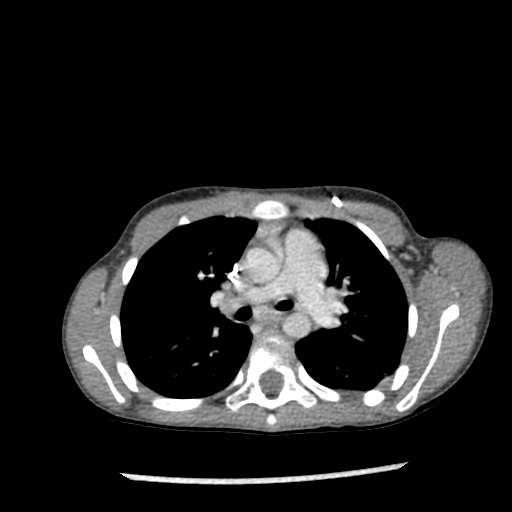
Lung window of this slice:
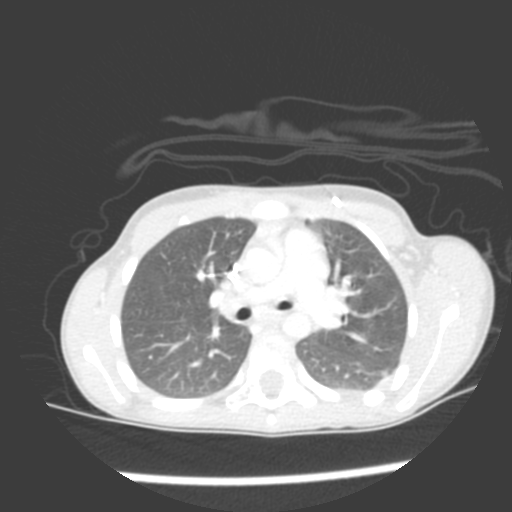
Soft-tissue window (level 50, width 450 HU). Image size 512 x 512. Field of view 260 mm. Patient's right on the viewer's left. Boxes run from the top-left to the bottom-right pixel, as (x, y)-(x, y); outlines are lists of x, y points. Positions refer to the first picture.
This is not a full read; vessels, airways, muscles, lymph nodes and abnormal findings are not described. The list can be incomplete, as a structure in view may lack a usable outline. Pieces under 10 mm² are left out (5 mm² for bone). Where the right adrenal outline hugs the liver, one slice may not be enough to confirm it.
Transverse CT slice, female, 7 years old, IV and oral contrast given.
Outlined structures:
Spinal canal: (261, 372)-(282, 392)
Right lung: outline (213, 215) (246, 217) (257, 225) (241, 257) (210, 298) (210, 304) (225, 315) (243, 306) (251, 309) (251, 345) (245, 361) (223, 389) (204, 397) (166, 397) (141, 383) (127, 362) (120, 325) (122, 296) (140, 258) (155, 242) (177, 226); 47.6 cm²
Left lung: outline (320, 220) (344, 222) (357, 229) (390, 266) (405, 297) (407, 322) (397, 364) (390, 372) (382, 371) (380, 377) (367, 387) (337, 383) (326, 385) (308, 372) (296, 352) (296, 345) (301, 340) (321, 330) (337, 330) (348, 322) (349, 314) (358, 315) (346, 299) (361, 290) (350, 287) (352, 276) (349, 273) (338, 279) (339, 260) (335, 262) (333, 281) (328, 280) (330, 263) (317, 226) with a hole (351, 331) (361, 335) (366, 342) (352, 338) (348, 334); 27.2 cm²
Esophagus: (262, 317)-(279, 333)
Bones: outline (86, 345) (89, 345) (93, 348) (100, 363) (112, 381) (114, 387) (124, 399) (122, 402) (119, 402) (115, 398) (106, 379) (98, 368) (84, 357) (83, 348); (109, 315)-(120, 346); (117, 362)-(137, 391); (122, 258)-(137, 283); (153, 398)-(201, 411); outline (260, 347) (271, 353) (278, 354) (281, 359) (280, 364) (290, 368) (295, 381) (315, 399) (313, 405) (305, 407) (294, 399) (273, 408) (261, 406) (254, 402) (245, 403) (236, 410) (227, 405) (227, 398) (233, 395) (246, 382) (250, 358) (252, 353) with a hole (270, 367) (273, 367) (284, 375) (283, 388) (274, 400) (267, 399) (258, 385) (260, 374); (233, 371)-(243, 384); (253, 200)-(286, 219); outline (300, 366) (302, 366) (308, 376) (315, 382) (334, 391) (338, 395) (338, 399) (335, 401) (324, 399) (305, 385) (298, 375) (298, 368); outline (357, 222) (362, 223) (368, 227) (379, 238) (387, 252) (388, 257) (386, 257) (381, 252) (374, 242) (357, 225); (364, 390)-(384, 406); (391, 365)-(408, 389); outline (452, 304) (455, 304) (458, 307) (459, 314) (446, 326) (443, 331) (437, 356) (421, 383) (414, 402) (407, 408) (400, 411) (396, 406) (412, 390) (428, 366) (437, 343) (440, 329) (440, 318) (443, 312); (409, 305)-(417, 336)
Skin surface: outline (199, 186) (364, 188) (391, 199) (424, 234) (454, 238) (467, 244) (484, 263) (492, 287) (489, 324) (475, 358) (443, 394) (408, 418) (373, 429) (329, 428) (286, 435) (164, 429) (133, 423) (102, 410) (82, 392) (64, 354) (62, 324) (70, 296) (86, 271) (115, 243) (143, 206) (170, 192)